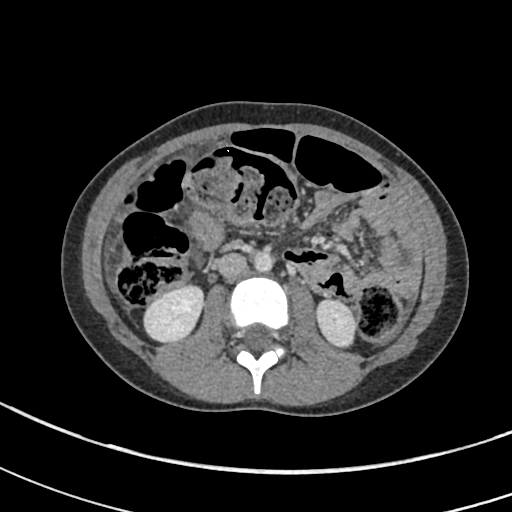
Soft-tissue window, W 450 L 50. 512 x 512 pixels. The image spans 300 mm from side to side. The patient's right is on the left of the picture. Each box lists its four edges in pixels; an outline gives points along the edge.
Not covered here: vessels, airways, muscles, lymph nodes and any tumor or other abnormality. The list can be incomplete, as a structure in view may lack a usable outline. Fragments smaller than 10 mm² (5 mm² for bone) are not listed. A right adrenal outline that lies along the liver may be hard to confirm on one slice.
Transverse CT slice, 10-year-old girl, with contrast.
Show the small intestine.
At left=183, top=209, right=225, bottom=252; outline (386, 179) (404, 196) (419, 228) (422, 252) (419, 291) (412, 309) (408, 311) (388, 283) (362, 283) (358, 287) (353, 311) (340, 299) (314, 293) (297, 270) (282, 259) (281, 252) (295, 246) (326, 250) (340, 256) (362, 279) (379, 261) (376, 235) (364, 217) (360, 219) (351, 241) (340, 237) (332, 228) (335, 221) (358, 206) (358, 198) (338, 205) (322, 221) (305, 231) (301, 231) (299, 225) (315, 206) (315, 191) (329, 190) (341, 196) (366, 194) (378, 189).
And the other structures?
- Large intestine: outline (262, 126) (296, 130) (345, 144) (374, 163) (382, 171) (383, 181) (364, 193) (343, 194) (329, 188) (313, 187) (300, 177) (298, 211) (287, 223) (276, 227) (232, 225) (187, 198) (170, 222) (183, 227) (190, 235) (190, 281) (158, 294) (141, 308) (123, 303) (114, 290) (121, 258) (115, 216) (127, 190) (150, 169) (177, 152) (237, 130); left=357, top=283, right=404, bottom=344
- Right kidney: outline (187, 285) (197, 286) (203, 292) (202, 310) (194, 327) (189, 334) (177, 341) (164, 343) (152, 339) (143, 326) (143, 316) (146, 308) (159, 296)
- Left kidney: left=316, top=299, right=355, bottom=348
- Skeleton: left=231, top=278, right=287, bottom=328; outline (278, 348) (282, 349) (283, 352) (278, 357) (277, 361) (264, 371) (261, 376) (259, 393) (255, 393) (252, 374) (245, 366) (238, 362) (238, 354) (243, 350) (252, 355) (255, 360) (258, 360) (264, 353) (269, 351) (275, 351)
- Outer skin contour: outline (230, 101) (312, 104) (351, 116) (408, 155) (433, 181) (451, 207) (463, 234) (469, 267) (463, 314) (450, 340) (431, 364) (390, 396) (360, 409) (317, 417) (253, 409) (184, 409) (151, 397) (123, 380) (97, 355) (77, 328) (64, 297) (60, 263) (68, 218) (82, 191) (111, 159) (157, 127) (201, 106)